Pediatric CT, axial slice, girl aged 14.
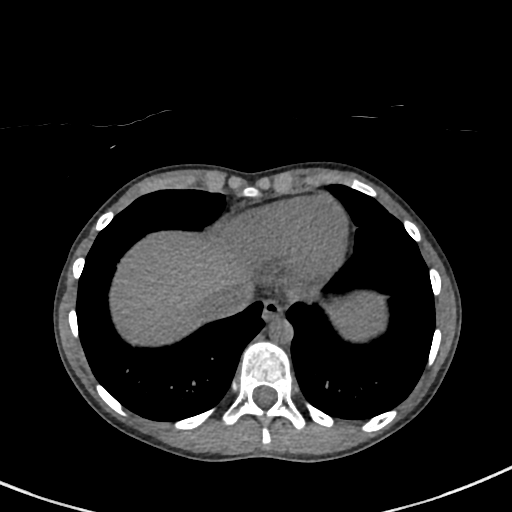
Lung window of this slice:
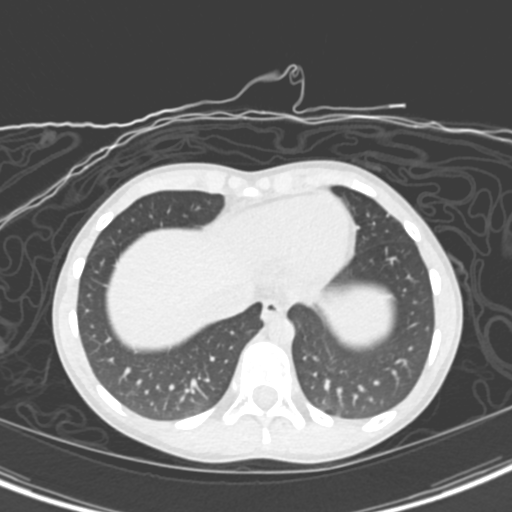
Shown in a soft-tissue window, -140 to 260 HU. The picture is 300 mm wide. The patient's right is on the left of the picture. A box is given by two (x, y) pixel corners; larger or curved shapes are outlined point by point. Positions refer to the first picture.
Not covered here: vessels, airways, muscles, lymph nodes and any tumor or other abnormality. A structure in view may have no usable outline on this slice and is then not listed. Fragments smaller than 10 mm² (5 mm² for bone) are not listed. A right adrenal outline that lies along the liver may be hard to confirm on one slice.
Anatomy:
[{"structure": "spinal canal", "location": ["outline (258, 386) (269, 386) (275, 390) (276, 400) (270, 407) (262, 408) (255, 403) (253, 399) (253, 393) (254, 389)"]},
{"structure": "right lung", "location": ["outline (159, 190) (200, 190) (221, 194) (225, 204) (221, 212) (200, 229) (148, 231) (119, 256) (106, 294) (107, 314) (118, 338) (134, 350) (171, 348) (207, 324) (235, 316) (256, 302) (261, 305) (259, 317) (263, 321) (263, 326) (241, 350) (223, 396) (204, 411) (169, 421) (151, 419) (129, 409) (96, 378) (80, 340) (76, 313) (78, 283) (97, 236) (135, 200) with a hole (193, 379) (198, 386) (193, 393) (187, 392) (185, 388)"]},
{"structure": "left lung", "location": ["outline (337, 184) (372, 198) (401, 223) (417, 245) (427, 268) (433, 295) (435, 323) (419, 378) (407, 396) (396, 405) (360, 419) (331, 415) (306, 398) (292, 360) (294, 325) (286, 315) (296, 303) (317, 307) (339, 341) (354, 347) (373, 344) (383, 338) (392, 325) (390, 293) (370, 285) (350, 285) (342, 289) (330, 285) (354, 255) (358, 229) (346, 206) (329, 189)"]},
{"structure": "heart", "location": ["outline (302, 188) (320, 188) (335, 198) (349, 221) (350, 247) (343, 263) (321, 288) (300, 301) (289, 302) (262, 289) (249, 277) (221, 241) (218, 228) (223, 219) (240, 206)"]},
{"structure": "esophagus", "location": ["outline (266, 298) (275, 299) (280, 303) (283, 308) (283, 315) (281, 317) (272, 318) (269, 321) (266, 321) (262, 318) (261, 315) (264, 309) (264, 301)"]},
{"structure": "liver", "location": ["outline (159, 231) (195, 231) (214, 236) (250, 280) (254, 295) (249, 304) (237, 313) (208, 321) (177, 341) (160, 346) (135, 345) (126, 340) (114, 324) (110, 289) (118, 264) (126, 252) (142, 238)", "outline (361, 290) (377, 292) (383, 296) (387, 306) (387, 323) (385, 329) (375, 337) (367, 341) (355, 342) (344, 338) (339, 333) (320, 302) (327, 299) (342, 298)"]},
{"structure": "skeleton", "location": ["(68, 310)-(77, 336)", "(72, 258)-(83, 277)", "(96, 212)-(112, 229)", "outline (99, 385) (119, 403) (120, 409) (124, 415) (117, 412) (103, 400) (97, 390) (97, 386)", "outline (210, 410) (212, 411) (210, 414) (200, 424) (195, 427) (190, 429) (182, 429) (176, 427) (176, 423)", "outline (260, 342) (273, 344) (287, 358) (291, 378) (289, 396) (304, 422) (299, 429) (283, 415) (269, 416) (267, 414) (278, 400) (278, 393) (273, 387) (266, 384) (257, 385) (252, 390) (252, 400) (262, 411) (260, 415) (244, 413) (229, 424) (224, 420) (224, 415) (240, 392) (244, 354) (251, 346)", "(244, 188)-(256, 195)", "(262, 429)-(270, 443)", "(308, 405)-(332, 426)", "(352, 180)-(375, 195)", "outline (392, 411) (395, 412) (394, 417) (384, 426) (373, 431) (366, 431) (363, 429) (363, 427) (374, 417)", "(404, 221)-(420, 240)", "(429, 330)-(440, 363)", "(430, 269)-(440, 294)"]},
{"structure": "outer skin contour", "location": ["outline (317, 161) (347, 164) (384, 183) (423, 222) (451, 267) (461, 304) (459, 337) (447, 371) (429, 401) (407, 423) (373, 445) (344, 457) (315, 462) (269, 457) (230, 461) (191, 459) (140, 441) (105, 420) (70, 378) (58, 351) (53, 324) (54, 299) (60, 275) (74, 242) (91, 218) (127, 183) (164, 166) (209, 164) (257, 172)"]}]